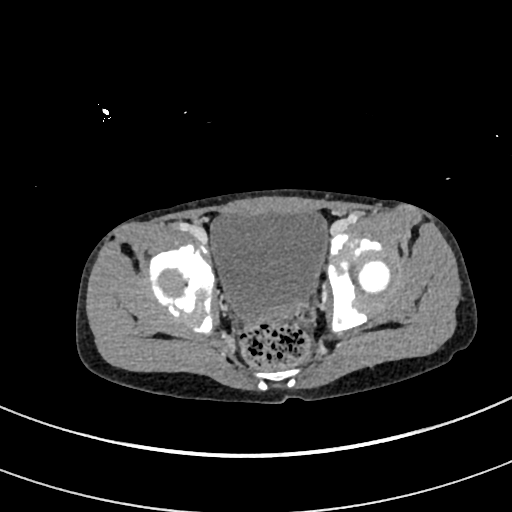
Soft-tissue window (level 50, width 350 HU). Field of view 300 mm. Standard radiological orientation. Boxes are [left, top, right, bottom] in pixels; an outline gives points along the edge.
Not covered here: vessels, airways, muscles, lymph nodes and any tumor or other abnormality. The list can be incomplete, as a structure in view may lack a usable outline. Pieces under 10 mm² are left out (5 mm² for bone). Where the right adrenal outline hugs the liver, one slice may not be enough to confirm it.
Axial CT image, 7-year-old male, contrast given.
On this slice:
[{"structure": "urinary bladder", "location": ["outline 263,211 317,212 326,222 327,242 317,279 306,300 289,313 250,321 238,316 226,298 211,248 210,225 221,214"]},
{"structure": "rectum", "location": ["outline 259,323 286,324 303,330 309,337 310,342 306,358 298,365 284,369 260,370 250,366 240,351 239,334 244,328"]},
{"structure": "large intestine", "location": ["[284, 303, 316, 322]"]},
{"structure": "left femoral head", "location": ["[359, 261, 389, 292]"]},
{"structure": "other bones", "location": ["outline 187,245 192,246 199,254 209,266 213,275 213,283 209,291 200,288 195,292 193,308 190,311 185,311 174,303 162,303 154,292 154,286 156,286 167,298 172,300 184,295 188,286 188,280 177,268 164,268 154,280 152,280 150,276 150,263 155,256 162,252 177,250", "[169, 306, 177, 315]", "[198, 317, 211, 331]", "[205, 300, 209, 308]", "[258, 382, 265, 391]", "[259, 370, 297, 379]", "[289, 380, 293, 385]", "outline 331,266 334,268 338,275 340,276 346,274 348,276 353,286 354,292 354,297 351,305 365,317 365,320 362,323 338,331 334,330 332,327 334,316 334,295 328,273 328,270", "[331, 234, 346, 253]", "[356, 239, 379, 253]"]},
{"structure": "skin surface", "location": ["outline 278,188 327,190 397,200 435,216 454,237 471,283 477,322 470,342 440,367 393,385 331,399 265,405 153,395 111,383 84,364 76,343 78,290 86,261 109,231 121,222 150,210 221,194"]}]